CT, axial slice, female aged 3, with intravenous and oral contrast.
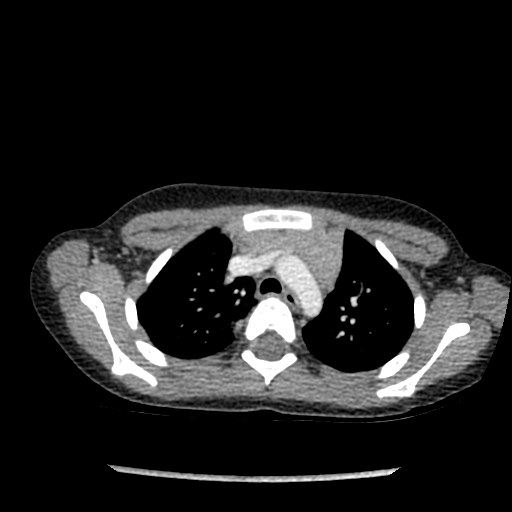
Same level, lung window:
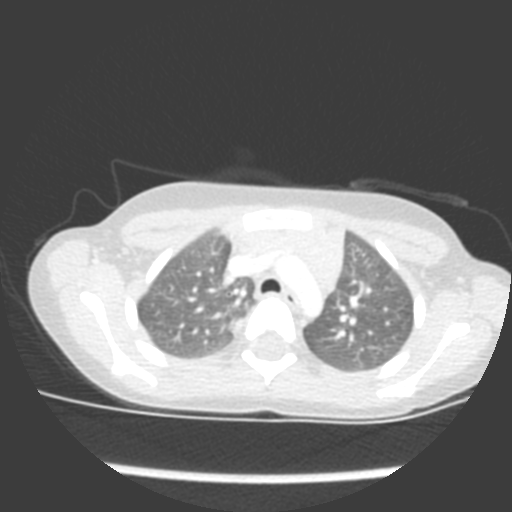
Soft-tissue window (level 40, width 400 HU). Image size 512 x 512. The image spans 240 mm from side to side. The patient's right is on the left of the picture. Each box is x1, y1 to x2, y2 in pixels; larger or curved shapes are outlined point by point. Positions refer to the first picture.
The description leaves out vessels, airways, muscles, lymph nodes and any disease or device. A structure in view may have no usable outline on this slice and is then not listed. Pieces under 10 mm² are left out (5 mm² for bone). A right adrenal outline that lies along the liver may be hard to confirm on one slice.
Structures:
| Label | Position |
|---|---|
| Right lung | outline [212, 230, 222, 234, 231, 244, 223, 282, 227, 285, 240, 277, 250, 278, 255, 286, 255, 302, 244, 316, 231, 323, 233, 338, 223, 348, 201, 357, 171, 355, 152, 341, 138, 318, 137, 303, 171, 258] |
| Thymus | outline [268, 229, 309, 230, 319, 233, 331, 241, 341, 252, 340, 266, 331, 287, 324, 289, 307, 260, 293, 249, 276, 248, 256, 253, 244, 253, 237, 249, 235, 241, 242, 234, 254, 230] |
| Spinal canal | x1=254 y1=329 x2=285 y2=359 |
| Esophagus | x1=281 y1=288 x2=300 y2=310 |
| Left lung | outline [347, 232, 357, 235, 377, 251, 405, 283, 413, 300, 413, 325, 400, 349, 377, 367, 353, 371, 338, 369, 320, 360, 309, 350, 302, 333, 304, 327, 319, 315, 326, 297, 336, 286, 342, 270] |
| Skeleton | outline [83, 292, 92, 293, 100, 299, 103, 304, 107, 324, 113, 341, 120, 351, 131, 361, 155, 378, 156, 384, 154, 386, 143, 378, 131, 372, 126, 372, 119, 375, 112, 371, 112, 366, 114, 364, 112, 349, 94, 313, 80, 299, 80, 294]; x1=125 y1=299 x2=137 y2=328; x1=137 y1=341 x2=165 y2=366; x1=146 y1=250 x2=171 y2=281; outline [247, 350, 250, 351, 257, 359, 270, 362, 278, 361, 288, 353, 294, 355, 296, 359, 291, 364, 275, 374, 267, 384, 265, 382, 265, 378, 242, 357, 242, 354]; x1=243 y1=210 x2=311 y2=231; x1=246 y1=297 x2=295 y2=341; x1=375 y1=241 x2=397 y2=266; outline [455, 323, 466, 323, 469, 326, 469, 331, 462, 336, 454, 338, 445, 346, 441, 353, 418, 379, 414, 385, 414, 390, 409, 395, 384, 395, 381, 397, 378, 396, 377, 392, 379, 390, 399, 383, 420, 370, 432, 357, 447, 329]; x1=380 y1=353 x2=408 y2=378; x1=414 y1=297 x2=425 y2=327 |
| Outer skin contour | outline [177, 183, 370, 193, 398, 198, 430, 212, 450, 229, 471, 255, 510, 276, 510, 303, 480, 375, 466, 388, 435, 403, 397, 415, 357, 419, 261, 411, 226, 413, 170, 409, 128, 401, 102, 388, 73, 363, 42, 323, 30, 294, 32, 268, 41, 251, 56, 236, 96, 224, 136, 196] |